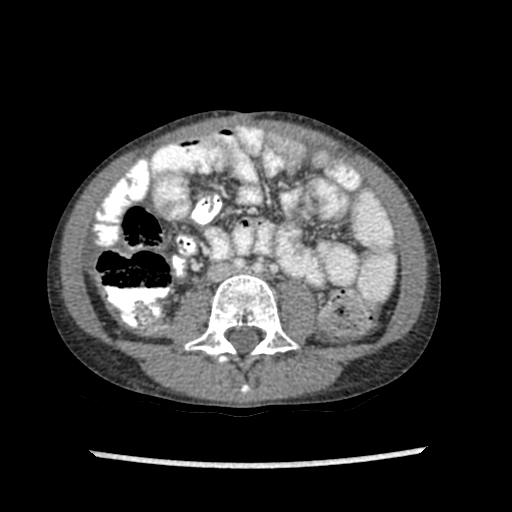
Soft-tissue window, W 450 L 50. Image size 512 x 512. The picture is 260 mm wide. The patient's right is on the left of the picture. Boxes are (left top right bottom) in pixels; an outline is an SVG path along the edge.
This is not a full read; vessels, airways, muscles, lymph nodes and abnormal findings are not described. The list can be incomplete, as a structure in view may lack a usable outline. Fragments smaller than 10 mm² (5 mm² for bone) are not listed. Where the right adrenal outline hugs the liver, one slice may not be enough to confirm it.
Transverse CT slice, 9-year-old female, with intravenous and oral contrast.
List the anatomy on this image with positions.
- Small intestine: outline M234 125L264 128L323 148L365 178L387 211L397 248L395 284L379 314L368 306L355 285L332 283L316 291L304 281L289 277L273 260L260 255L207 261L200 254H194L189 260L186 280L181 284L170 258L176 250L175 235L187 233L202 240L206 238L183 220L164 221L157 209L145 201L131 203L120 213L116 244L98 246L94 243L91 234L94 212L107 191L135 160L171 142Z with a hole M255 155L262 157L264 173L269 179L284 170L291 175L305 165L315 166L324 173L278 192L285 219L282 223L247 215L238 219L229 233L211 223L222 204L220 194L217 191L205 192L194 204L191 201L190 178L195 174L218 171L230 173L239 180L234 202L262 205L259 176L251 160Z with a hole M349 213L352 232L366 247L361 255L352 247L331 239L318 240L314 249L303 242V227L311 218L335 222Z
- Large intestine: outline M135 204L152 208L163 223L166 239L161 250L175 280L165 327L152 335L138 334L117 318L98 286L92 267L96 255L103 249L128 250L121 240L119 225L125 210Z; outline M338 287H354L358 290L366 309L375 318V326L367 334L353 341L323 343L318 340L316 335V318L330 293Z
- Skeleton: outline M240 275L258 278L267 285L272 292L281 330L297 347L272 354H252L267 333L256 325L237 324L223 332L235 353L210 354L202 349L185 348L187 343L201 337L207 331L213 299L220 285L227 279Z; (242 386 247 391)
- Outer skin contour: outline M215 110L283 111L328 124L375 153L409 189L435 243L440 298L437 319L427 345L399 377L362 395L330 403L246 409L209 407L124 389L89 369L65 344L52 318L47 272L54 232L73 194L103 160L128 142L179 118Z